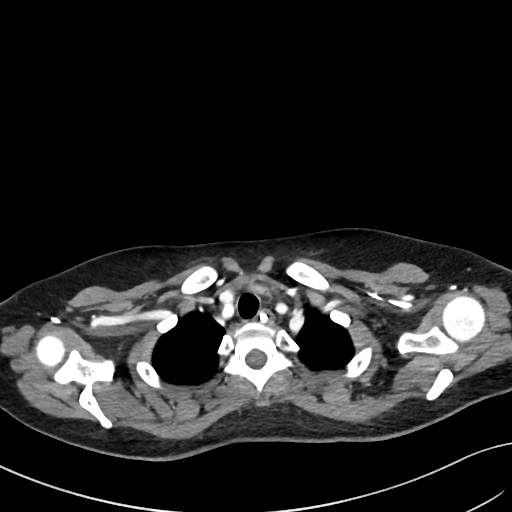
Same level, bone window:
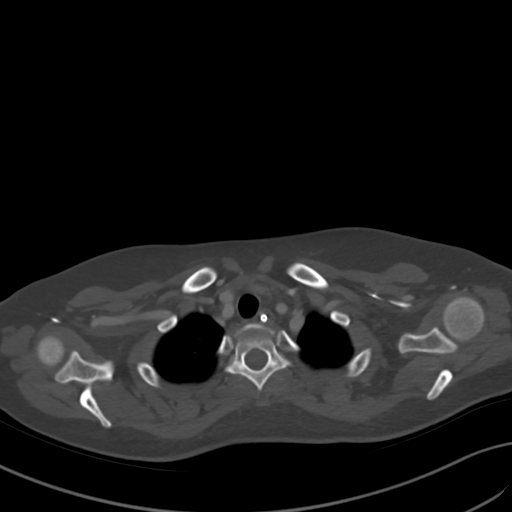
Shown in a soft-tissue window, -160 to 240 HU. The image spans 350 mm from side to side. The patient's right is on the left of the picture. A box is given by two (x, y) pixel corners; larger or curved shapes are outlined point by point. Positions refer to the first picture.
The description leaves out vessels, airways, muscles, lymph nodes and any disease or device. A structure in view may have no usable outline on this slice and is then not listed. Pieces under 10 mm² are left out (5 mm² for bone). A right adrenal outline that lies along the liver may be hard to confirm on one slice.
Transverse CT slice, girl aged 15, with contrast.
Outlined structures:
Right lung: outline (194, 310) (209, 313) (224, 329) (217, 349) (218, 368) (216, 373) (203, 383) (174, 385) (164, 381) (157, 373) (151, 361) (152, 351) (161, 335) (173, 328) (180, 317)
Spinal canal: outline (253, 349) (258, 349) (266, 353) (267, 360) (264, 364) (259, 366) (252, 366) (246, 362) (246, 354)
Esophagus: outline (262, 308) (266, 308) (272, 312) (274, 316) (274, 321) (271, 325) (257, 323) (254, 320)
Left lung: outline (309, 308) (318, 309) (349, 333) (355, 350) (353, 356) (342, 368) (314, 371) (300, 361) (298, 357) (300, 348) (296, 342) (296, 336) (304, 323) (305, 314)
Bones: outline (47, 336) (52, 336) (58, 339) (63, 347) (63, 354) (61, 358) (53, 365) (48, 365) (42, 362) (38, 357) (37, 353) (37, 348) (40, 341); outline (73, 350) (77, 351) (84, 360) (96, 363) (110, 361) (112, 363) (113, 372) (111, 379) (109, 381) (96, 380) (91, 385) (92, 395) (104, 416) (111, 423) (109, 427) (104, 426) (93, 414) (80, 405) (79, 397) (86, 387) (84, 383) (75, 380) (60, 383) (54, 377) (68, 360); outline (139, 362) (146, 362) (152, 367) (157, 376) (157, 387) (148, 384) (139, 374) (137, 370) (137, 365); outline (170, 314) (174, 314) (177, 317) (176, 323) (166, 331) (160, 332) (157, 328) (158, 324) (160, 322) (165, 321); outline (205, 266) (211, 268) (216, 273) (215, 280) (202, 290) (194, 293) (183, 292) (182, 285) (185, 280) (196, 270); (219, 335)-(233, 354); outline (280, 330) (285, 331) (297, 345) (298, 349) (295, 351) (286, 349) (289, 344) (283, 336) (281, 337) (279, 345) (276, 345) (275, 348) (290, 362) (290, 365) (275, 371) (266, 380) (260, 390) (246, 377) (239, 374) (232, 374) (225, 370) (235, 353) (235, 347) (240, 337) (266, 336) (275, 344) (276, 336) with a hole (254, 347) (262, 350) (267, 356) (265, 365) (259, 370) (250, 368) (245, 363) (244, 359) (245, 355); outline (248, 323) (261, 324) (273, 330) (274, 333) (272, 335) (267, 331) (249, 329) (235, 335) (238, 330); outline (296, 262) (304, 263) (313, 268) (325, 279) (328, 286) (324, 289) (314, 288) (294, 279) (288, 274) (287, 270) (291, 265); outline (336, 310) (348, 316) (350, 322) (347, 326) (344, 326) (334, 321) (330, 317) (330, 314); outline (366, 348) (370, 349) (370, 358) (367, 366) (358, 375) (352, 377) (349, 376) (347, 374) (349, 363) (357, 354); outline (434, 327) (436, 327) (446, 337) (456, 344) (457, 348) (454, 351) (440, 354) (423, 351) (406, 351) (402, 353) (399, 350) (398, 343) (400, 338) (405, 333) (424, 334); outline (443, 369) (447, 369) (451, 372) (452, 379) (436, 397) (428, 399) (426, 396) (427, 393) (432, 387) (438, 374); outline (459, 297) (466, 297) (474, 300) (478, 303) (483, 312) (483, 322) (480, 329) (474, 335) (463, 340) (452, 336) (446, 329) (443, 320) (444, 310) (447, 305)
Skin surface: outline (338, 228) (382, 230) (454, 246) (510, 268) (511, 391) (389, 439) (329, 443) (249, 441) (167, 461) (128, 459) (76, 447) (36, 431) (1, 411) (0, 302) (22, 288) (97, 256) (126, 248) (261, 240)